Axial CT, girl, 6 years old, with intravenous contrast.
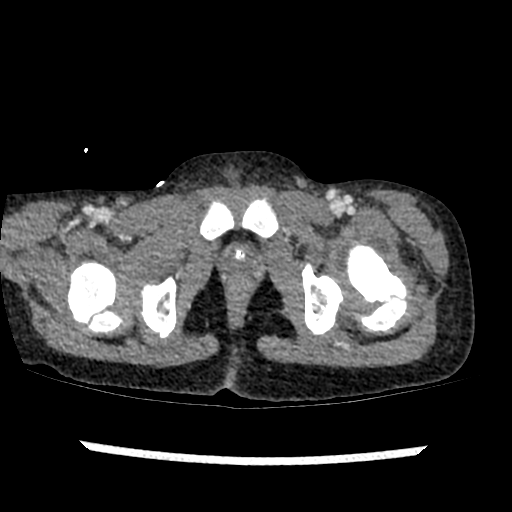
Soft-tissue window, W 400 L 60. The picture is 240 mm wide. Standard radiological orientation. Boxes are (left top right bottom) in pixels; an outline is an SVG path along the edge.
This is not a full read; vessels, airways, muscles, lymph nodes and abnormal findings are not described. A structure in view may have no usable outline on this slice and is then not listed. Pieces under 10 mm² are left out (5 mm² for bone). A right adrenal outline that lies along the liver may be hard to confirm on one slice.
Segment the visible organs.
| Structure | Location |
|---|---|
| Upper right femur | outline M87 263H97L104 266L115 278V299L105 309L118 316L120 321L115 328L109 331H94L85 323L77 321L68 303L71 274L79 266Z; area 6.0 cm² |
| Rectum | (225 275 253 304); area 1.5 cm² |
| Upper left femur | outline M355 245H365L372 248L383 260L388 270L397 276L405 287V310L396 323L388 329H370L361 320L363 316H370L385 302L377 299L372 302L368 301L350 281L348 257L351 248Z; area 6.9 cm² |
| Remaining bones | (141 277 176 337); (200 202 234 239); (242 199 278 237); (302 264 343 334) |
| Body surface (skin) | outline M236 151L277 154L310 176L326 182L390 181L425 192L441 202L456 220L463 236L472 280L473 338L461 366L447 378L423 386L316 401L266 402L226 394L176 395L93 385L68 378L25 358L1 302V210L10 199L23 193L64 189L146 191L163 184L178 166L192 158Z |